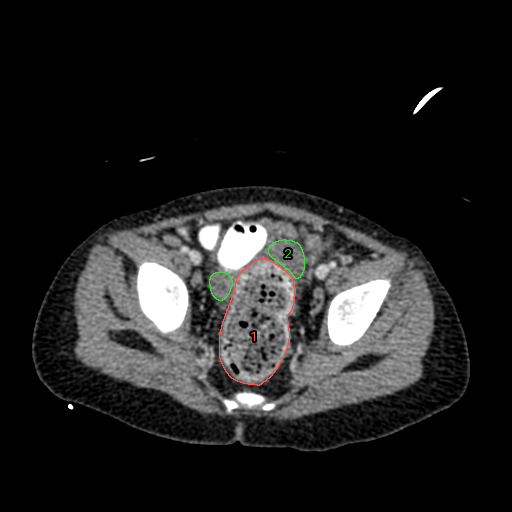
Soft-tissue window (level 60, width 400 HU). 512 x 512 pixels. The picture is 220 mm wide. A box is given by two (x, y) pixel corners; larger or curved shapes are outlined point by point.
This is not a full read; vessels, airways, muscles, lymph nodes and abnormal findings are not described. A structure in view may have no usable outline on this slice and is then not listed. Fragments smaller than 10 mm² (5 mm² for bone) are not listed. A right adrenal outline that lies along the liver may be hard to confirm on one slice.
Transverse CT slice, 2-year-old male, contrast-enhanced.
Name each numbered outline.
1: rectum
2: urinary bladder
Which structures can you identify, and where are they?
The large intestine is at (175, 226)-(191, 244). Small intestine at outline (265, 216) (303, 224) (311, 233) (331, 236) (333, 242) (320, 259) (310, 266) (306, 249) (299, 241) (290, 237) (279, 237) (267, 245) (262, 255) (232, 275) (214, 264) (197, 238) (199, 228) (207, 223) (220, 221) (227, 228) (236, 220). The urinary bladder is at (209, 271)-(232, 300); (268, 239)-(304, 278). Rectum: outline (259, 258) (271, 260) (285, 270) (293, 280) (295, 293) (292, 309) (287, 315) (289, 342) (285, 353) (272, 375) (257, 385) (237, 381) (225, 371) (219, 358) (219, 334) (237, 276). Bones: outline (144, 262) (154, 262) (170, 270) (183, 282) (187, 291) (188, 304) (184, 318) (179, 326) (171, 331) (163, 332) (160, 330) (140, 306) (137, 278) (139, 268); (226, 402)-(235, 408); (237, 393)-(263, 406); (264, 404)-(271, 409); outline (377, 279) (387, 280) (389, 287) (363, 334) (350, 344) (339, 345) (334, 343) (329, 336) (327, 325) (328, 311) (333, 299) (341, 292). Skin surface: outline (244, 185) (278, 186) (326, 198) (405, 238) (423, 253) (455, 306) (467, 343) (469, 376) (456, 401) (390, 435) (327, 450) (308, 451) (192, 444) (159, 437) (69, 403) (44, 384) (32, 355) (36, 317) (57, 271) (83, 240) (104, 224) (126, 214) (195, 192).